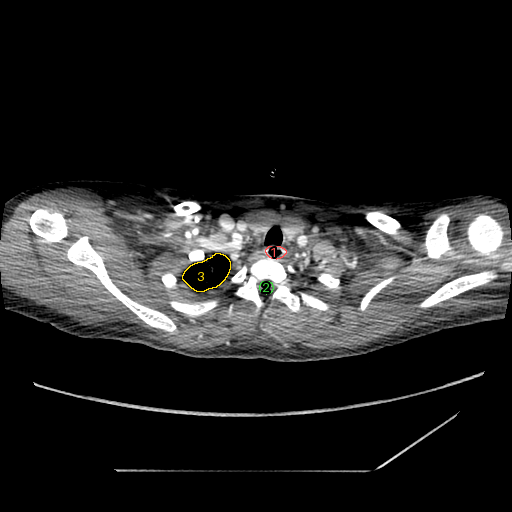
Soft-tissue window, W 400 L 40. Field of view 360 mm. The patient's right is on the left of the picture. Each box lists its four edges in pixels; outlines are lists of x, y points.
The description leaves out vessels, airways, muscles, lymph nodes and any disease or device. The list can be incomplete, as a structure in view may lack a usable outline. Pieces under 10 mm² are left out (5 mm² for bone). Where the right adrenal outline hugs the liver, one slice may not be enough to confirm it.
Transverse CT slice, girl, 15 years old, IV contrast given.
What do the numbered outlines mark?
1: esophagus
2: spinal canal
3: right lung
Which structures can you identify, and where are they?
Spinal canal: left=259, top=281, right=273, bottom=294
Right lung: left=182, top=253, right=230, bottom=291
Esophagus: left=265, top=246, right=286, bottom=259
Bones: left=29, top=209, right=67, bottom=242; outline (84, 236) (87, 237) (87, 241) (92, 249) (102, 259) (111, 282) (132, 301) (166, 316) (175, 326) (172, 331) (165, 331) (145, 323) (136, 313) (108, 290) (89, 268) (75, 264) (68, 258) (68, 250); left=162, top=274, right=176, bottom=287; left=171, top=302, right=215, bottom=315; left=174, top=202, right=199, bottom=216; left=188, top=252, right=204, bottom=260; left=194, top=216, right=199, bottom=221; left=232, top=267, right=246, bottom=282; outline (268, 258) (276, 261) (282, 266) (285, 272) (285, 278) (282, 280) (284, 282) (283, 285) (288, 288) (289, 292) (297, 297) (299, 301) (299, 307) (295, 311) (292, 310) (281, 299) (273, 296) (274, 292) (281, 283) (278, 282) (277, 284) (268, 277) (258, 279) (255, 283) (258, 296) (261, 301) (261, 305) (259, 307) (251, 299) (247, 299) (238, 295) (238, 290) (253, 275) (251, 271) (252, 266) (259, 260); left=288, top=266, right=293, bottom=271; outline (302, 294) (311, 296) (319, 300) (326, 306) (326, 308) (321, 310) (306, 305) (302, 298); left=319, top=274, right=339, bottom=288; outline (389, 278) (392, 279) (391, 281) (382, 287) (369, 300) (365, 308) (362, 309) (361, 303) (365, 296) (374, 287); left=367, top=212, right=399, bottom=233; outline (488, 271) (493, 272) (494, 275) (494, 277) (488, 282) (466, 289) (432, 305) (422, 305) (422, 303) (425, 300) (446, 284) (464, 276) (479, 274); left=426, top=215, right=449, bottom=258; left=468, top=215, right=502, bottom=254
Skin surface: outline (70, 180) (130, 182) (222, 195) (279, 194) (338, 203) (422, 202) (490, 196) (501, 201) (510, 216) (510, 295) (503, 312) (495, 319) (450, 327) (362, 355) (320, 361) (195, 357) (119, 339) (81, 337) (12, 310) (1, 294) (1, 217) (7, 204) (18, 194) (36, 186)